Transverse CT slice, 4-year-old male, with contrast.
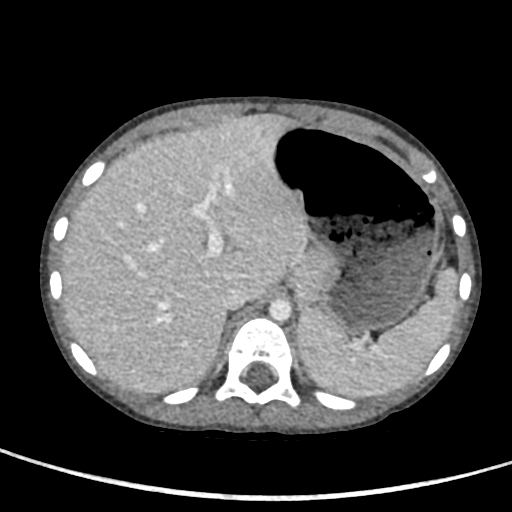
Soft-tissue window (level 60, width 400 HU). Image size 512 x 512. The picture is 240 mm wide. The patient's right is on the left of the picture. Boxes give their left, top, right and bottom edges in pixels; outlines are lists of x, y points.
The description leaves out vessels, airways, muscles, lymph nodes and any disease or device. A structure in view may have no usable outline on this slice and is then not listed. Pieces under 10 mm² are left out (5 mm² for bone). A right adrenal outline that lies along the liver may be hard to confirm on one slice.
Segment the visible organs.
| Structure | Location |
|---|---|
| Spinal canal | outline (254, 365) (264, 365) (271, 371) (272, 380) (270, 384) (263, 389) (257, 389) (252, 387) (246, 379) (247, 371) |
| Liver | outline (254, 114) (278, 114) (301, 122) (279, 130) (269, 148) (271, 169) (299, 212) (302, 229) (299, 247) (285, 273) (256, 299) (249, 300) (236, 288) (226, 292) (226, 316) (217, 349) (209, 367) (200, 377) (185, 386) (163, 392) (145, 393) (124, 388) (96, 365) (78, 342) (68, 322) (63, 293) (63, 256) (72, 218) (102, 174) (134, 148) |
| Spleen | outline (449, 267) (457, 275) (451, 322) (431, 358) (412, 378) (388, 391) (351, 396) (331, 391) (310, 376) (302, 362) (297, 339) (302, 310) (312, 308) (325, 314) (345, 333) (349, 348) (372, 350) (383, 334) (407, 320) (434, 297) (438, 277) |
| Stomach | outline (295, 125) (338, 132) (378, 148) (407, 170) (436, 206) (437, 244) (427, 286) (413, 308) (390, 325) (351, 335) (319, 304) (320, 295) (333, 272) (333, 263) (308, 234) (300, 206) (276, 175) (271, 160) (271, 147) (276, 136) |
| Pancreas | outline (310, 245) (318, 247) (328, 257) (332, 268) (318, 297) (313, 301) (305, 301) (297, 295) (294, 289) (292, 272) |
| Bones | left=50, top=271, right=62, bottom=298; left=54, top=217, right=68, bottom=240; left=71, top=343, right=96, bottom=374; left=82, top=162, right=103, bottom=185; left=164, top=388, right=196, bottom=403; outline (256, 318) (269, 320) (283, 332) (291, 355) (289, 380) (299, 399) (295, 406) (279, 399) (259, 403) (248, 402) (236, 395) (222, 400) (216, 397) (216, 393) (227, 378) (228, 352) (236, 334) (244, 324) with a hole (253, 360) (262, 360) (271, 364) (279, 376) (276, 384) (258, 395) (238, 380) (240, 372); left=316, top=392, right=354, bottom=409; left=423, top=171, right=435, bottom=182; left=426, top=344, right=449, bottom=374; left=453, top=215, right=465, bottom=236; left=459, top=273, right=471, bottom=299 |
| Skin surface | outline (223, 96) (317, 99) (373, 111) (418, 139) (437, 159) (457, 189) (473, 223) (479, 247) (481, 289) (477, 311) (469, 334) (448, 371) (432, 389) (405, 409) (367, 427) (334, 433) (170, 433) (145, 426) (106, 402) (75, 374) (62, 355) (42, 304) (40, 251) (46, 223) (63, 188) (84, 159) (113, 131) (135, 116) (173, 102) |